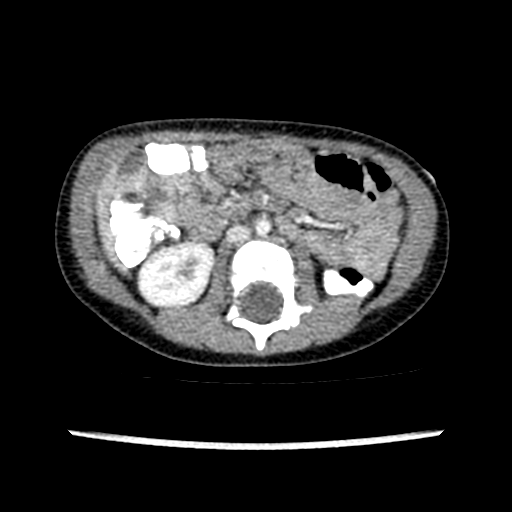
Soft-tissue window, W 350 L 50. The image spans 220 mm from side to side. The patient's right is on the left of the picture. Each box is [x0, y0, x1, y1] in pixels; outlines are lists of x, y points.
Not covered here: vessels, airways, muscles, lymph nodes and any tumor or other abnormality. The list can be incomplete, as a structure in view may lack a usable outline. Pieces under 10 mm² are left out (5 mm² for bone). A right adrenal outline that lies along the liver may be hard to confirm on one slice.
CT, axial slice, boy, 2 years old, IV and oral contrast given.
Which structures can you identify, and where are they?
Vertebral canal at [246, 291, 280, 315]. Liver: outline 111,167 115,169 115,181 109,194 107,205 109,232 112,237 112,244 116,257 126,267 129,273 129,278 124,276 117,270 108,259 100,235 97,219 96,198 98,186 106,172. The gallbladder is at [119, 150, 145, 175]. The small bowel is at outline 254,139 346,150 373,159 385,167 400,195 404,215 399,243 381,281 369,278 355,263 323,263 304,240 285,237 276,218 267,210 252,209 244,217 230,222 217,241 186,239 181,228 168,222 164,214 145,213 146,203 143,200 126,201 123,194 114,189 121,176 134,176 146,168 157,175 189,170 203,172 210,165 206,159 209,146. Large bowel: outline 115,193 121,194 125,203 143,202 144,205 141,210 146,216 163,216 168,224 174,225 180,231 180,238 173,241 165,232 163,234 164,238 150,249 141,261 135,265 126,266 116,251 110,226 110,203; [145, 143, 208, 173]; [322, 265, 373, 296]. Right kidney: outline 189,242 206,244 213,253 213,265 203,290 193,301 182,305 164,306 150,303 142,294 138,284 138,273 142,264 160,250. Bone at outline 251,241 266,241 287,251 295,279 293,299 298,306 311,307 309,311 299,315 299,322 295,326 272,332 265,339 264,346 260,350 256,347 256,340 249,331 235,326 232,320 227,318 233,306 236,307 239,318 260,325 278,320 282,313 283,295 270,281 251,281 234,295 231,280 234,274 232,269 234,256 243,245. Body surface (skin): outline 168,118 251,118 326,124 374,136 406,152 432,177 447,212 448,255 435,291 409,320 376,343 336,359 300,366 223,368 195,365 160,355 119,333 75,296 62,274 55,248 58,199 70,165 93,138 123,124.